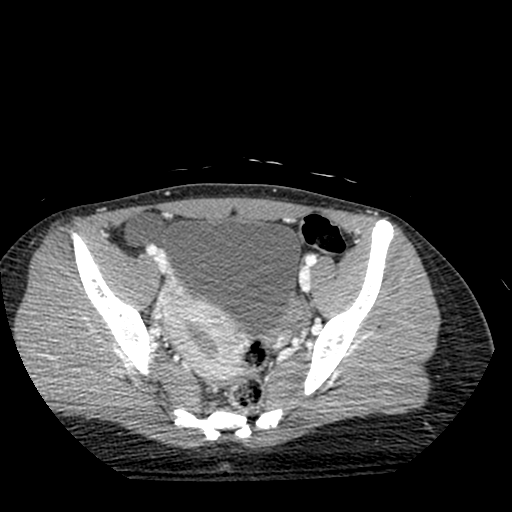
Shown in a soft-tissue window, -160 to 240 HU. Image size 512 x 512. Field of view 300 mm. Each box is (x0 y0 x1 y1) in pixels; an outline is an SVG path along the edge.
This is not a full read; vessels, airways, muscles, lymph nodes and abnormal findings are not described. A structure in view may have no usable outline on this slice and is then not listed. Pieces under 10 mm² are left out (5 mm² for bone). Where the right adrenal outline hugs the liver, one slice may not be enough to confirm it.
CT, axial slice, girl aged 13, with intravenous contrast.
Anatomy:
The small intestine is at (124 211 167 246). Urinary bladder: outline M230 217L286 226L299 242L295 289L289 295L287 309L275 325L255 337H250L224 308L191 295L174 274L167 253L157 244L161 233L174 223L217 221Z. Uterus and cervix at outline M173 277L195 300L226 311L250 338L240 357L244 373L227 387L203 380L166 335L163 305Z; outline M271 330H275L283 334H288L290 336L289 341L285 345L276 349L273 343L264 337Z. The rectum is at outline M254 339H262L269 342L273 347L274 356L265 367L261 377L263 382V401L261 406L254 413H243L232 406L228 393L232 385L246 373V366L242 356Z. Gonad (ovary) at outline M294 292L297 295L302 294L304 296L311 313V321L308 325H304L301 327L300 335L283 332L275 328L286 314L290 305L291 295Z. Large intestine at (298 211 347 254). Bones: outline M73 234L79 236L86 245L106 285L117 298L137 310L148 334L152 336L149 343L156 345L149 353L151 357L147 363L148 372L146 374L131 364L107 327V323L87 296L77 268Z; outline M177 409H183L199 420L207 419L216 411H224L242 415L245 417V423L251 432L247 437L242 438L236 435V432L241 428L240 426L215 428L214 429L219 433V435L215 439H207L203 430L199 427L177 425L175 422L177 416L174 413V411Z; (256 409 282 428); outline M382 219L391 224L393 236L386 252L380 289L375 301L331 373L316 389L306 394L304 382L312 362L313 345L324 326L335 315L349 308L358 296L367 269L372 229L376 222Z. Skin surface: outline M198 182L290 186L380 208L410 224L461 275L487 321L493 350L471 394L428 445L388 473L278 481H152L133 479L117 471L66 428L40 394L16 346L1 289V257L29 228L65 208Z.